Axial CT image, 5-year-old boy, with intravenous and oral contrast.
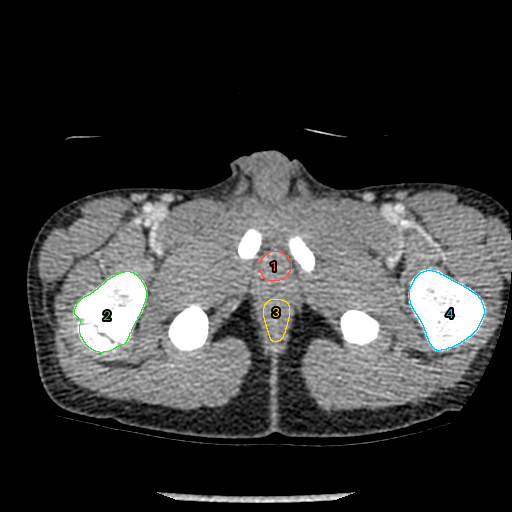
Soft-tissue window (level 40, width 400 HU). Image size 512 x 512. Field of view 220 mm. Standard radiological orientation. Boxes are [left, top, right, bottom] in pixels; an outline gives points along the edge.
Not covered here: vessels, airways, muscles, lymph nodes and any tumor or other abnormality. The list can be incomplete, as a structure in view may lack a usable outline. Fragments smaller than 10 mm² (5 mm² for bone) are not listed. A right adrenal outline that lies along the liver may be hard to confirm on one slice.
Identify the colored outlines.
1: prostate
2: right proximal femur
3: rectum
4: left proximal femur
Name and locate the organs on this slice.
[{"structure": "right proximal femur", "location": ["outline 124,271 133,272 141,279 146,289 145,302 124,344 109,351 95,351 88,347 80,336 80,320 74,314 74,308 82,297 110,277"]},
{"structure": "prostate", "location": ["outline 270,251 282,252 287,255 291,261 291,269 288,274 282,279 267,280 262,276 260,272 260,260 266,253"]},
{"structure": "rectum", "location": ["outline 270,299 281,299 286,301 289,305 289,317 285,332 283,337 278,341 272,341 270,339 263,317 264,304"]},
{"structure": "left proximal femur", "location": ["outline 426,270 439,272 463,285 477,294 483,304 484,314 477,329 460,343 446,349 436,350 431,346 410,304 409,288 414,278"]},
{"structure": "other bones", "location": ["outline 190,304 197,305 206,315 208,321 208,332 204,343 200,347 191,350 181,350 174,345 169,337 168,331 174,319 185,309 189,308", "[238, 229, 261, 258]", "[289, 237, 314, 270]", "outline 348,310 362,311 377,322 378,331 374,339 367,343 360,344 350,343 344,338 340,322 341,317"]},
{"structure": "skin surface", "location": ["outline 263,151 288,156 333,186 353,188 406,182 454,184 491,197 510,214 511,278 507,299 510,304 489,359 467,398 452,411 410,427 367,436 325,439 281,436 216,439 178,435 79,415 57,404 46,391 39,374 27,299 28,261 34,241 46,221 70,202 105,190 206,186 220,179 241,158"]}]